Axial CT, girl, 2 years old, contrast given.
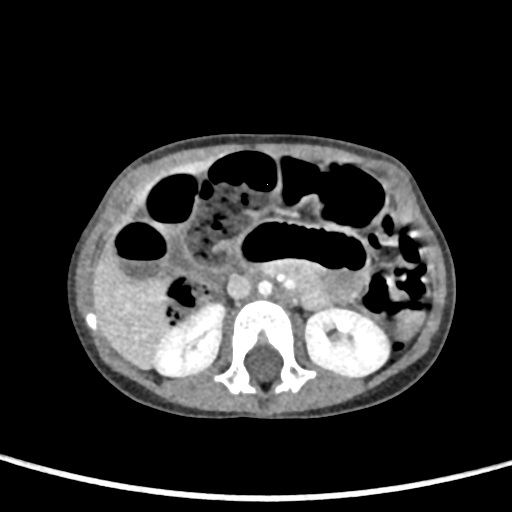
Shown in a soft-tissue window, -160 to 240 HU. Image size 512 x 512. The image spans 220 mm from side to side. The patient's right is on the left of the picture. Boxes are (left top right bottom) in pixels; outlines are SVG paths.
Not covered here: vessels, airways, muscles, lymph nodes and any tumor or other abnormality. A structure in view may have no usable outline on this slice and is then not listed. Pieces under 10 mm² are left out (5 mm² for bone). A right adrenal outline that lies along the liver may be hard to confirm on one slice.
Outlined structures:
[{"structure": "liver", "location": ["outline M211 158H214L213 161L199 173L180 170L161 176L146 193L143 202L136 206L132 217L113 236L115 257L126 278L131 281L160 280L165 285V332L155 348L151 367L143 369L113 347L100 325L94 297L96 268L107 242L134 198L149 182L170 168Z"], "area": "12.2 cm²"},
{"structure": "large intestine", "location": ["outline M240 149L260 150L274 157L277 194L266 215L256 219L238 236L234 251L240 265L227 275L225 296L200 305L168 329L166 282L160 278L127 277L118 258L115 236L127 224L148 217L146 198L162 178L173 173L202 174L220 156Z", "outline M388 206L415 228L427 261L432 292L425 320L408 349L399 354L391 352L392 345L384 326L358 307L370 263L369 246L358 232L377 224Z"], "area": "42.9 cm²"},
{"structure": "gallbladder", "location": ["(134 206 146 219)"]},
{"structure": "right kidney", "location": ["outline M211 302L220 304L225 310L218 349L213 362L204 370L192 375L166 376L160 373L155 368L153 361L161 341L189 316Z"], "area": "6.5 cm²"},
{"structure": "duodenum", "location": ["outline M266 218L345 232L360 239L367 249L368 262L361 291L350 301L335 302L328 295L318 265L312 261L283 259L252 265L244 263L237 254V243L250 227Z"], "area": "11.3 cm²"},
{"structure": "spinal canal", "location": ["outline M261 345L272 346L280 353L282 357V364L279 374L269 381H260L253 377L246 368L244 362L247 352L252 348Z"]},
{"structure": "pancreas", "location": ["outline M286 261L309 262L318 268L326 293L325 304L322 308L306 310L301 306L300 293L295 281L288 275L277 271L275 268L279 262Z"], "area": "2.7 cm²"},
{"structure": "stomach", "location": ["outline M282 153L348 162L371 172L387 191V202L381 215L368 227L352 229L288 208L278 192L281 183L278 157Z"], "area": "11.3 cm²"},
{"structure": "left kidney", "location": ["outline M328 309L357 312L383 330L389 343V355L379 368L363 377L353 378L325 369L311 359L305 339L306 323L315 313Z"], "area": "8.5 cm²"},
{"structure": "bones", "location": ["(86 314 96 328)", "outline M260 300L278 305L284 311L291 327L295 362L302 369L315 372V375L307 379L295 392L289 388L279 392L275 390L283 382L281 370L284 360L270 343L263 329L257 333L255 343L243 358V365L249 377L248 384L255 391L233 393L223 382L216 381L214 378L225 373L232 364V338L236 317L246 305Z"]},
{"structure": "skin surface", "location": ["outline M209 135H308L342 140L383 152L396 159L411 174L447 243L455 277V303L447 336L430 367L412 385L377 405L331 416L289 420L206 419L146 406L121 392L100 373L80 342L68 306L67 274L74 246L110 184L131 162L161 146Z"]}]